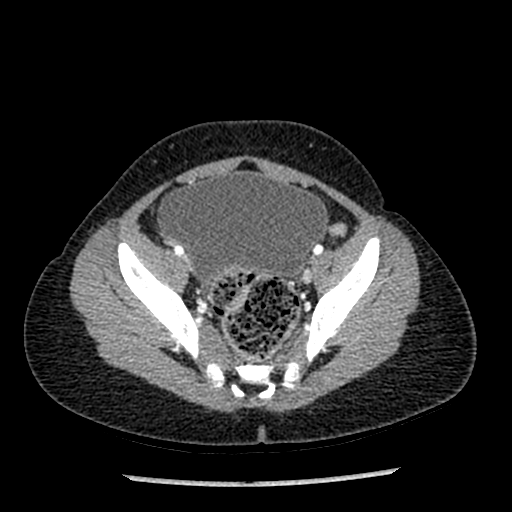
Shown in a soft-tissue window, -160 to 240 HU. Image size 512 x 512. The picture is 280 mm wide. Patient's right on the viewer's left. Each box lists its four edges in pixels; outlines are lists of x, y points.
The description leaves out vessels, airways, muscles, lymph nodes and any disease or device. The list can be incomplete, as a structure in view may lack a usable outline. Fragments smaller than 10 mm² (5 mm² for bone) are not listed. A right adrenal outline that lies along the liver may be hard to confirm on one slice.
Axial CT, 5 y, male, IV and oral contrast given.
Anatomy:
- Large intestine: left=208, top=270, right=252, bottom=318; left=330, top=223, right=346, bottom=236; about 4.6 cm² on this slice
- Urinary bladder: outline (231, 171) (258, 172) (277, 178) (314, 194) (323, 202) (327, 214) (323, 235) (309, 252) (298, 274) (283, 276) (235, 266) (204, 280) (191, 271) (180, 245) (162, 233) (157, 215) (165, 195) (181, 186); about 41.3 cm² on this slice
- Rectum: outline (263, 275) (279, 278) (296, 290) (300, 313) (294, 330) (277, 351) (264, 360) (256, 361) (238, 355) (230, 347) (223, 332) (222, 322) (251, 282); about 14.3 cm² on this slice
- Skeleton: outline (122, 243) (127, 244) (143, 266) (157, 280) (167, 285) (180, 297) (197, 326) (198, 352) (195, 357) (181, 342) (178, 334) (172, 332) (159, 321) (125, 282) (118, 257) (118, 247); left=207, top=364, right=223, bottom=381; left=231, top=385, right=243, bottom=396; left=237, top=365, right=271, bottom=382; left=260, top=383, right=274, bottom=398; left=284, top=362, right=298, bottom=388; outline (371, 238) (376, 238) (379, 245) (378, 262) (373, 279) (367, 290) (309, 360) (306, 354) (306, 345) (310, 336) (312, 316) (319, 300) (352, 269) (353, 264) (359, 259)
- Outer skin contour: outline (252, 119) (306, 124) (339, 141) (364, 165) (387, 204) (432, 246) (457, 282) (473, 321) (476, 354) (467, 381) (446, 402) (409, 419) (346, 437) (298, 444) (196, 446) (172, 443) (117, 431) (64, 408) (39, 385) (24, 350) (24, 317) (39, 276) (96, 203) (153, 144) (195, 124)